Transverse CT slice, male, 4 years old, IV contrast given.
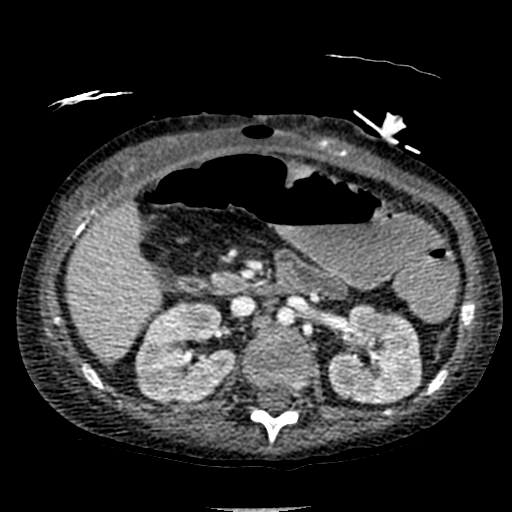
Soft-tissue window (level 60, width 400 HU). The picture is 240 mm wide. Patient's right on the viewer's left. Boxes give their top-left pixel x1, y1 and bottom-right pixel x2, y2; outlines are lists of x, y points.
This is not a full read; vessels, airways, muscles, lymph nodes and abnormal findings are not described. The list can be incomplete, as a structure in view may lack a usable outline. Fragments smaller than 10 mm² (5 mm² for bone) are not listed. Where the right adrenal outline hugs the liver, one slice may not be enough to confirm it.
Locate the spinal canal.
Outline [270, 383, 282, 384, 289, 391, 291, 400, 289, 405, 285, 409, 273, 412, 264, 409, 260, 405, 259, 393, 263, 387].
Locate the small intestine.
Outline [281, 248, 288, 248, 294, 251, 302, 260, 341, 279, 347, 285, 346, 297, 343, 299, 332, 299, 317, 291, 297, 292, 289, 287, 283, 280, 278, 279, 273, 254].
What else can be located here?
Liver: outline [127, 201, 136, 206, 139, 251, 159, 281, 162, 297, 129, 349, 121, 357, 107, 362, 87, 346, 72, 320, 67, 302, 66, 276, 74, 248, 84, 232, 104, 214]
Pancreas: outline [216, 271, 231, 272, 241, 277, 246, 282, 246, 285, 238, 291, 232, 293, 220, 292, 212, 286, 210, 280, 210, 275]
Duodenum: outline [180, 276, 194, 276, 202, 278, 207, 282, 207, 287, 205, 290, 199, 293, 184, 293, 177, 291, 173, 287, 172, 282]; x1=253 y1=283 x2=285 y2=296
Large intestine: outline [236, 151, 270, 152, 298, 160, 369, 188, 432, 225, 448, 243, 459, 274, 457, 301, 449, 317, 440, 323, 420, 319, 386, 283, 369, 291, 359, 289, 303, 255, 248, 213, 177, 206, 159, 208, 145, 200, 146, 190, 162, 174, 208, 156]
Right kidney: outline [190, 302, 215, 307, 221, 318, 210, 337, 189, 339, 184, 345, 185, 352, 191, 358, 201, 360, 227, 349, 233, 352, 235, 362, 223, 380, 201, 399, 166, 402, 149, 398, 140, 390, 136, 380, 138, 350, 149, 325, 158, 315, 173, 306]
Left kidney: outline [358, 305, 398, 314, 415, 330, 421, 377, 414, 391, 402, 399, 386, 404, 354, 401, 341, 396, 330, 381, 328, 367, 336, 354, 361, 352, 349, 316]
Bones: x1=54 y1=318 x2=59 y2=323; x1=82 y1=364 x2=101 y2=387; outline [255, 410, 262, 410, 273, 418, 276, 418, 285, 412, 291, 411, 297, 414, 297, 419, 293, 423, 287, 423, 283, 425, 278, 430, 273, 440, 270, 440, 266, 427, 261, 422, 252, 419, 251, 416]; x1=428 y1=371 x2=446 y2=392; x1=462 y1=304 x2=473 y2=324
Skin surface: outline [210, 113, 251, 118, 311, 114, 350, 120, 372, 136, 383, 138, 436, 170, 471, 203, 487, 232, 497, 261, 502, 288, 502, 317, 495, 344, 480, 377, 470, 392, 441, 420, 386, 445, 324, 457, 293, 461, 214, 461, 145, 449, 95, 435, 64, 418, 44, 398, 20, 352, 16, 301, 28, 248, 50, 200, 80, 162, 127, 130, 159, 118]